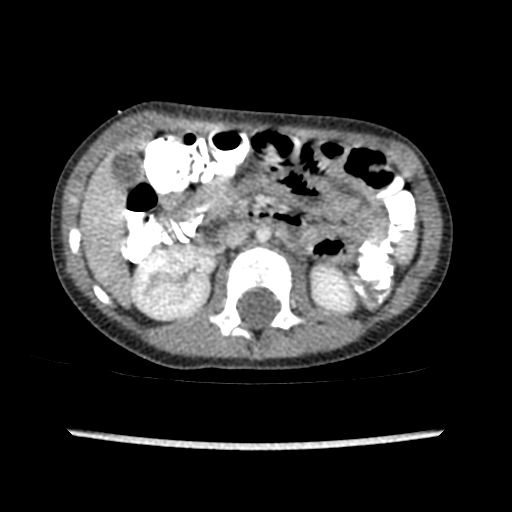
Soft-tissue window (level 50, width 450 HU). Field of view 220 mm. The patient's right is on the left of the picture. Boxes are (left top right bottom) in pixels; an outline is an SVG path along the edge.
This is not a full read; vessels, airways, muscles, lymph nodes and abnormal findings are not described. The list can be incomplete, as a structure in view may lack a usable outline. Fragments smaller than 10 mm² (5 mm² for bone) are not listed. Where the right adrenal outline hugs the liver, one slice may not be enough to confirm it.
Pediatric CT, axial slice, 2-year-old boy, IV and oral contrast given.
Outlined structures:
Liver: outline M112 150L114 153L109 160V174L124 197L119 250L129 279L130 302L126 307L102 285L92 271L86 257L81 230L84 193L96 168Z; (116 134 147 149)
Gallbladder: outline M125 152L135 154L142 162V169L139 178L127 186L118 184L113 179L111 173V160L115 155Z
Large intestine: outline M224 125L239 126L247 134L248 151L234 175H214L202 183L190 182L180 191L162 195L153 216L182 223L190 218L194 208L209 204L210 209L193 237L187 242L160 246L137 263L124 259L121 243L125 231V189L143 177L146 145L164 134L183 131L207 136L214 128Z; outline M397 173H400L405 180L404 189L415 197L416 224L412 231H404L401 234L394 250L391 293L375 310L370 311L356 295L346 275L345 266L356 259L358 245L363 240L367 239L373 245L379 246L386 237L390 225L389 214L384 199L376 197V193L384 190Z
Right kidney: outline M174 245L202 247L213 252V270L205 275L211 279L210 287L203 304L195 312L176 319H158L146 314L135 304L131 294L132 281L142 260L157 250Z
Small intestine: outline M259 127L283 130L300 138L330 136L367 141L384 149L393 161L395 173L390 182L375 193L377 199L383 200L388 217L387 231L378 244L369 238L360 240L354 259L342 265L303 260L299 251L311 232L307 219L286 207L275 196L259 193L249 206H229L211 213L209 202L194 206L183 221L156 215L161 198L182 192L191 183L205 184L215 177L232 179L250 150L249 133Z
Duodenum: outline M228 208L294 212L305 219L309 232L300 246L293 250L286 245L283 233L277 227L250 222L230 227L225 234L226 242L221 251L204 246L199 237L203 224L211 215Z
Spinal canal: outline M254 289H262L270 292L275 297L278 303V308L274 317L268 323L260 326L249 325L240 317L238 313V303L241 296L245 292Z
Left kidney: outline M317 264H332L342 272L356 301V306L351 311L345 313L329 311L319 306L314 301L311 293L310 271L312 267Z
Spleen: (395 232 416 264)
Bones: (69 228 80 253); (94 286 109 303); outline M255 247L273 251L285 259L291 278L289 310L301 320L286 329L273 326L271 323L281 309V302L269 288L256 285L244 291L235 306L240 319L237 327L245 330L249 337L233 335L230 332L223 335L219 326L211 321L210 317L220 314L224 309L228 272L234 260L241 253Z
Skin surface: outline M151 101L353 118L383 126L406 138L433 169L451 215V254L435 294L416 316L376 347L349 359L305 369H173L150 362L111 340L81 313L60 282L51 249L52 201L60 175L80 144L115 114Z